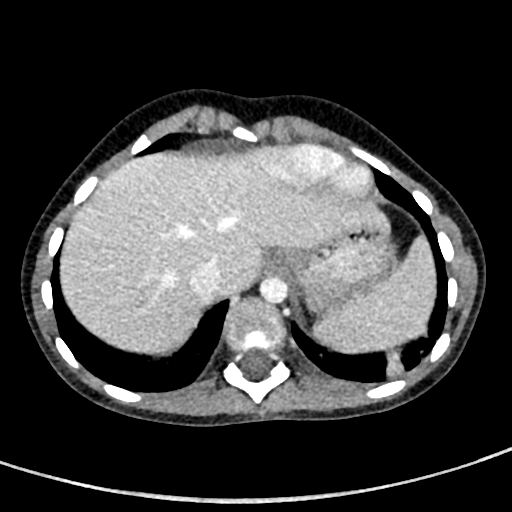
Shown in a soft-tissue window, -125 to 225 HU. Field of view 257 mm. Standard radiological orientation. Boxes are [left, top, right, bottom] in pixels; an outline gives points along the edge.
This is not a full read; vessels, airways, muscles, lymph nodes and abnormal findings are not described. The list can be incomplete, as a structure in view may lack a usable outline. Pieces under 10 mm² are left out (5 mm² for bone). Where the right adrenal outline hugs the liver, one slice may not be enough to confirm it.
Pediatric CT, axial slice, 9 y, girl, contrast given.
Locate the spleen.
Outline 419,235 425,238 433,260 435,296 429,316 416,336 387,349 349,352 328,345 311,331 319,318 367,293 388,277 403,261.
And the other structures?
- Right lung: outline 54,288 61,309 70,324 97,349 127,363 154,368 160,364 171,366 186,348 196,341 207,319 220,305 225,305 225,312 217,342 199,372 188,383 170,389 129,389 97,375 74,354 60,332 54,307; [152, 141, 162, 149]
- Liver: outline 162,152 229,156 294,188 329,190 349,197 370,199 384,213 391,232 377,227 348,227 307,248 274,250 268,255 260,278 249,288 234,293 222,292 220,262 216,257 210,258 201,263 190,277 190,286 201,303 201,311 174,348 159,354 143,354 116,347 88,330 70,308 61,281 63,247 83,204 117,168 136,158
- Heart: outline 298,142 324,146 348,160 364,164 371,174 370,193 366,196 355,196 327,188 296,186 231,153 261,146
- Spinal canal: [239, 348, 272, 378]
- Esophagus: [271, 251, 296, 272]
- Stomach: outline 356,227 389,233 395,244 398,263 366,292 321,316 314,316 308,311 304,296 294,280 294,260 300,252
- Left lung: [298, 339, 314, 358]; outline 332,362 334,362 338,366 342,366 346,370 348,369 347,364 349,362 352,362 354,366 366,366 369,363 371,363 374,366 377,366 378,369 375,372 374,378 371,380 353,379 351,377 335,375 330,372 328,370 328,364; outline 379,172 390,178 404,190 429,220 429,225 434,234 436,246 442,260 442,272 445,281 445,313 443,315 443,323 437,334 432,332 432,322 436,315 438,302 440,300 441,269 438,265 438,260 436,258 436,252 433,247 432,240 426,232 422,222 404,203 395,201 384,194 378,186 378,181 376,178 376,175
- Bones: [41, 280, 52, 308]; [48, 228, 63, 255]; [56, 338, 77, 367]; [74, 177, 97, 204]; [104, 385, 140, 401]; [132, 135, 150, 153]; outline 280,362 289,371 287,377 270,389 259,402 254,401 245,390 231,384 224,376 224,370 229,364 233,363 241,372 243,378 249,382 258,383 267,379 271,375 271,371; [233, 127, 256, 141]; [242, 331, 270, 348]; outline 353,148 361,150 376,158 383,163 390,172 385,173 362,159 353,152; outline 394,381 403,381 404,385 401,389 392,394 378,398 370,397 367,394 370,390 374,388; [413, 191, 432, 213]; [431, 334, 449, 361]; [438, 232, 453, 261]; [448, 278, 457, 306]
- Skin surface: outline 195,88 246,96 303,94 340,104 385,134 455,198 481,243 485,288 479,313 463,350 436,384 407,403 370,415 336,420 185,426 138,419 102,407 74,390 55,371 32,332 22,302 21,269 32,231 64,180 115,124 155,98